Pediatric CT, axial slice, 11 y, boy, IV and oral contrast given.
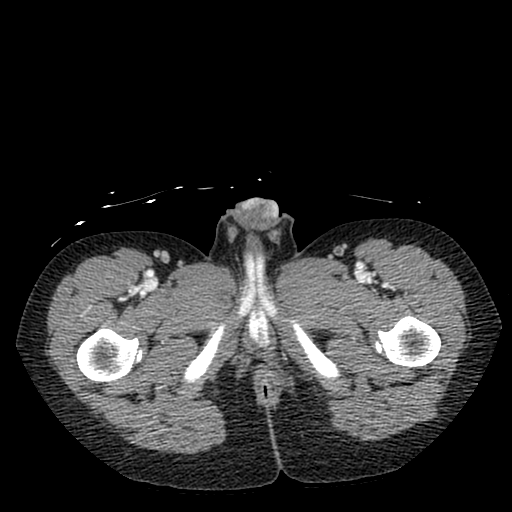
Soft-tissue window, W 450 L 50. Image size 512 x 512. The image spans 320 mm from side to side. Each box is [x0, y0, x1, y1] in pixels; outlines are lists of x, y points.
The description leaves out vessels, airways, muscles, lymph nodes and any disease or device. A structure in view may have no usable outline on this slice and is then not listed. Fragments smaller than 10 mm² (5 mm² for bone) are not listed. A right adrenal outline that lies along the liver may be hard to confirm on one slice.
Outlined structures:
| Label | Position |
|---|---|
| Right proximal femur | outline 102,328 111,329 127,340 140,337 143,355 127,375 110,381 93,382 85,378 81,373 77,364 76,350 78,344 85,337; 10.8 cm² |
| Left proximal femur | outline 405,316 414,316 425,322 439,335 441,341 440,350 437,356 425,365 417,367 397,365 391,362 384,352 379,353 376,348 375,343 380,338 378,332 391,330 398,320; 9.5 cm² |
| Other bones | outline 222,325 223,332 217,344 215,353 206,370 198,378 193,381 188,381 185,378 186,369 203,350 219,326; outline 295,323 299,325 299,327 311,342 335,365 338,374 336,376 326,377 322,375 313,366 307,354 304,351 304,348 297,338 293,327 |
| Skin surface | outline 249,198 265,198 280,208 290,219 295,238 302,244 336,226 357,220 407,218 425,222 452,238 483,279 499,317 499,330 489,359 473,389 448,423 395,469 364,479 324,484 281,477 261,487 225,491 153,485 125,475 87,447 58,417 32,379 18,348 18,327 36,281 62,248 93,234 127,230 169,234 197,248 206,248 212,242 222,216 |